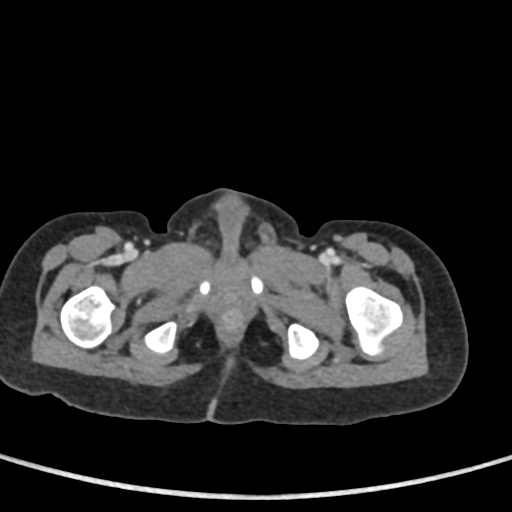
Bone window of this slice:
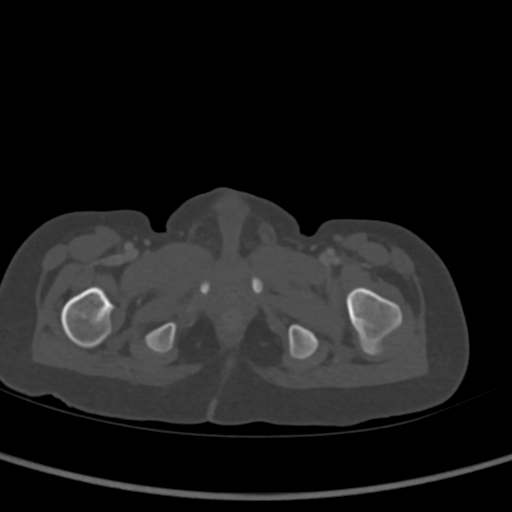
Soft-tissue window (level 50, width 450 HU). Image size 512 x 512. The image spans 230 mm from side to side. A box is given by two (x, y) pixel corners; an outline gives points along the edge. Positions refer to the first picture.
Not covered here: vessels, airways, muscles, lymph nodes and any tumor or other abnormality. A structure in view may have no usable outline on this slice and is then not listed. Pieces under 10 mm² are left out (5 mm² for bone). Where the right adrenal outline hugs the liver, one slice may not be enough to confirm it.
Transverse CT slice, male, 2 years old, with contrast.
Structures:
Upper right femur at (60, 286)-(114, 348). Rectum at (214, 308)-(246, 347). Upper left femur at outline (357, 287) (372, 290) (397, 303) (401, 309) (401, 324) (383, 338) (384, 350) (376, 355) (368, 355) (362, 350) (358, 333) (348, 316) (346, 295) (351, 289). Remaining bones: (146, 323)-(175, 352); (252, 279)-(261, 291); (288, 325)-(317, 359). Body surface (skin): outline (223, 189) (264, 199) (307, 229) (337, 220) (370, 220) (401, 227) (423, 241) (440, 259) (453, 282) (467, 331) (467, 362) (452, 393) (441, 402) (419, 411) (350, 425) (224, 425) (109, 417) (1, 385) (1, 272) (37, 229) (57, 217) (90, 211) (129, 211) (160, 223) (192, 198).